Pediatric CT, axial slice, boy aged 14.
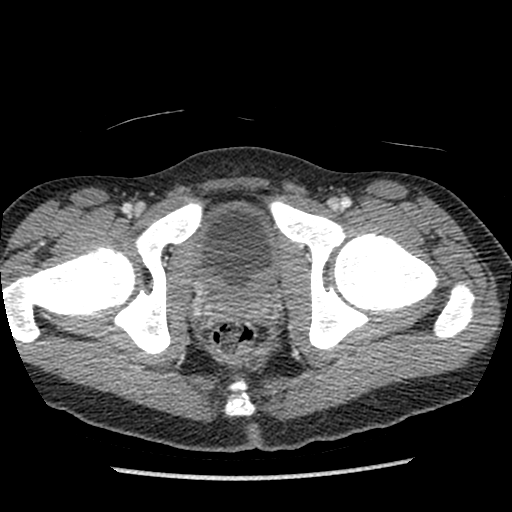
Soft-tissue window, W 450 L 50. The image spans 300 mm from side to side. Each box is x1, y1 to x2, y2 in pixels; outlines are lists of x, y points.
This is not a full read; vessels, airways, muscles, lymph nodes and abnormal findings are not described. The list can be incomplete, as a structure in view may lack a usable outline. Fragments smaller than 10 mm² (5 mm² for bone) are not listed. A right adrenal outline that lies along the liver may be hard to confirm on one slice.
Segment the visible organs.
Right proximal femur: outline [99, 249, 116, 251, 129, 262, 133, 273, 133, 288, 129, 296, 119, 304, 83, 314, 62, 313, 32, 303, 33, 321, 39, 334, 29, 342, 17, 341, 10, 329, 2, 290, 19, 280]; 23.0 cm²
Urinary bladder: outline [233, 201, 254, 204, 265, 212, 277, 248, 277, 266, 273, 274, 265, 282, 243, 289, 218, 285, 193, 269, 196, 242, 206, 216, 218, 204]; 20.7 cm²
Prostate: outline [204, 288, 238, 293, 271, 288, 276, 292, 279, 299, 279, 312, 277, 317, 270, 323, 251, 316, 234, 316, 216, 319, 208, 325, 201, 326, 195, 317, 195, 297]; 8.7 cm²
Rectum: outline [227, 321, 251, 322, 257, 328, 257, 347, 243, 362, 231, 363, 221, 361, 210, 352, 207, 346, 206, 340, 209, 332, 216, 325]; 6.3 cm²
Left proximal femur: outline [369, 234, 393, 242, 428, 267, 437, 278, 434, 290, 415, 304, 397, 310, 370, 310, 351, 303, 338, 285, 338, 259, 349, 243]; outline [459, 284, 466, 286, 470, 290, 473, 300, 472, 314, 469, 321, 457, 334, 451, 337, 442, 337, 437, 335, 433, 331, 433, 327, 443, 309, 449, 304, 452, 299, 453, 288]; 24.1 cm²
Other bones: outline [190, 203, 200, 207, 198, 226, 180, 243, 165, 244, 159, 257, 166, 278, 166, 324, 170, 342, 157, 354, 147, 353, 114, 321, 140, 290, 148, 295, 152, 291, 153, 278, 138, 252, 136, 241, 154, 222]; outline [243, 392, 248, 397, 248, 401, 253, 406, 254, 409, 249, 414, 231, 415, 226, 411, 226, 405, 229, 401, 230, 402, 235, 398, 239, 397]; x1=231 y1=382 x2=245 y2=389; outline [274, 202, 324, 217, 342, 228, 345, 237, 329, 253, 322, 268, 323, 287, 332, 287, 345, 304, 360, 311, 368, 319, 362, 326, 347, 333, 336, 344, 338, 346, 322, 349, 309, 340, 312, 314, 309, 276, 312, 268, 311, 250, 306, 243, 301, 246, 299, 242, 292, 241, 278, 227, 271, 208]
Skin surface: outline [235, 146, 276, 150, 340, 172, 390, 171, 420, 176, 452, 192, 482, 221, 510, 253, 510, 298, 484, 370, 464, 398, 389, 427, 298, 449, 203, 453, 95, 427, 52, 406, 43, 397, 23, 362, 1, 301, 2, 214, 18, 197, 44, 182, 72, 176, 142, 176, 199, 152]